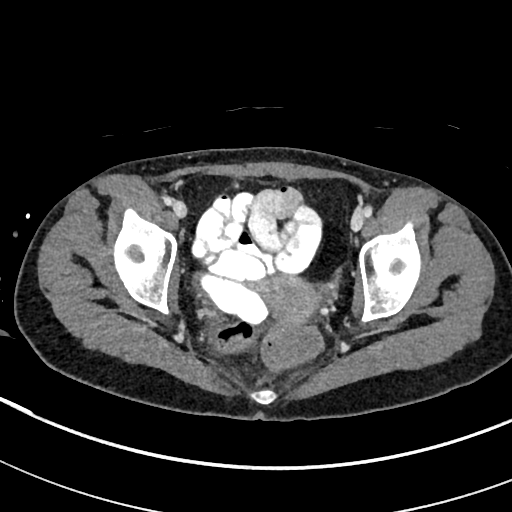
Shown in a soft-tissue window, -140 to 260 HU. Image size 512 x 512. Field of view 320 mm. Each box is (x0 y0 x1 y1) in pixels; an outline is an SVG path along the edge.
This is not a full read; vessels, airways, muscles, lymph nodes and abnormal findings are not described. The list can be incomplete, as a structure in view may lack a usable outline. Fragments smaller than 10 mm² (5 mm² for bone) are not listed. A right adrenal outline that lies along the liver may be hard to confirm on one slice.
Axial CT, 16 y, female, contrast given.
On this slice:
| Structure | Location |
|---|---|
| Small intestine | outline M283 185L297 190L305 204L322 220L321 240L307 267L301 273L277 274L264 281L260 291L269 320L262 325L234 313L202 306L192 290L191 276L198 262L190 251L201 214L222 192L233 198L242 191L255 195L266 188Z; 49.3 cm² |
| Large intestine | outline M221 314H232L252 324L257 329L259 338L254 353L239 357H212L206 352L204 346V325L209 318Z; 8.1 cm² |
| Rectum | outline M274 322L307 325L317 328L323 340L321 352L312 360L297 367L279 372L271 371L263 362L259 347L264 330Z; 9.9 cm² |
| Uterus and cervix | outline M278 276H296L302 278L318 291L320 298L319 304L309 319L302 322H291L278 319L272 314L263 296L262 288L267 281Z; 8.4 cm² |
| Bones | outline M129 208L142 219L171 234L176 241V254L167 285V313L136 300L124 285L116 269L114 246L122 228L124 213Z with a hole M133 243L137 244L144 254L145 258L140 263L133 262L125 253Z; (252 390 273 403); outline M409 222L412 224L420 259L419 275L411 295L397 312L363 321L364 292L359 265L360 251L364 244L375 237L395 233Z with a hole M396 258L405 265L399 274H393L389 270Z |
| Skin surface | outline M252 146L314 150L406 174L434 186L470 210L510 257V361L474 383L426 401L376 413L316 421H239L169 411L89 387L49 367L21 334L14 316V288L18 272L28 245L46 215L81 184L118 164L192 150L245 149Z |